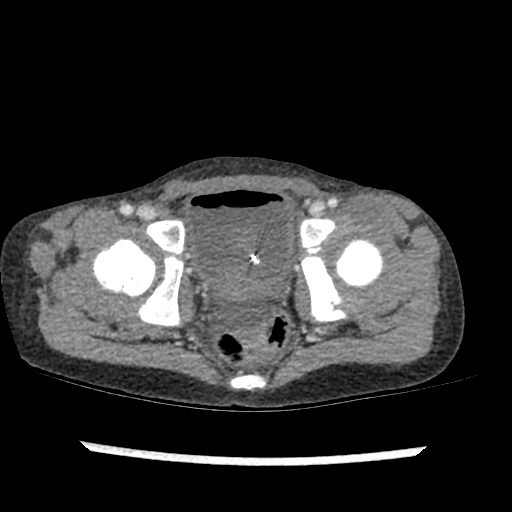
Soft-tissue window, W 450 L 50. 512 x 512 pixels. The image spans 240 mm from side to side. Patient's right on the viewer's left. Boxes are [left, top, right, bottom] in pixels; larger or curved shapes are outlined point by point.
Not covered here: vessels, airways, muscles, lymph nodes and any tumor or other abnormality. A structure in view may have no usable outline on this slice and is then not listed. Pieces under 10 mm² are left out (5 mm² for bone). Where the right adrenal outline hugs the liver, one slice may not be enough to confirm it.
Axial CT image, 6 y, female, contrast-enhanced.
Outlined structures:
Urinary bladder: outline 236,187 274,190 289,198 293,214 293,255 286,278 213,281 201,278 196,272 189,250 186,201 198,192
Rectum: outline 243,301 276,304 283,307 289,315 289,341 268,367 245,371 234,369 225,362 214,345 212,330 216,317 226,306
Uterus and cervix: outline 256,281 279,282 281,284 281,291 278,297 271,301 243,299 227,302 215,302 210,296 210,288 215,283
Right proximal femur: outline 122,239 129,240 135,244 154,264 154,274 150,284 136,296 105,288 99,282 95,272 97,256
Left proximal femur: outline 355,239 362,239 371,243 378,250 381,257 381,266 377,275 371,281 363,285 352,285 346,282 338,273 336,265 347,245
Other bones: outline 170,256 173,256 183,263 177,293 179,321 174,325 149,323 140,317 138,311 164,280 164,260; outline 163,220 176,220 182,223 184,229 184,241 183,248 180,253 177,254 163,249 146,232 150,224; [231, 375, 265, 388]; outline 314,218 330,220 334,223 335,227 320,242 318,245 319,249 315,253 309,253 307,251 307,248 302,245 300,227 304,220; outline 307,256 316,256 322,260 341,300 339,303 335,304 333,308 335,310 341,310 345,314 344,317 335,320 320,321 317,320 311,313 310,290 301,265 302,260
Outer skin contour: outline 224,156 259,157 298,164 395,192 426,212 449,243 463,295 461,340 446,367 431,379 404,388 266,409 216,408 139,399 54,375 28,362 18,347 1,302 1,237 21,219 40,210 135,188 190,162